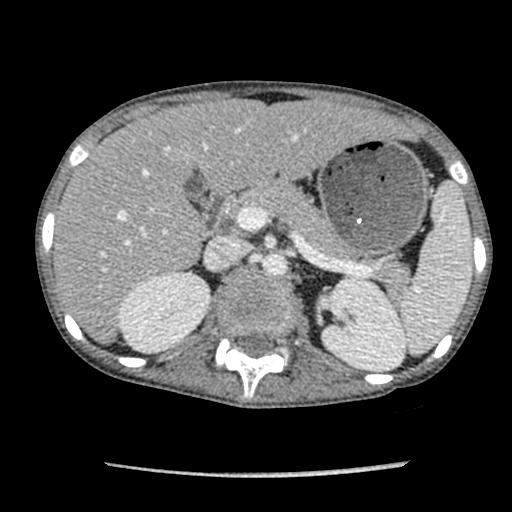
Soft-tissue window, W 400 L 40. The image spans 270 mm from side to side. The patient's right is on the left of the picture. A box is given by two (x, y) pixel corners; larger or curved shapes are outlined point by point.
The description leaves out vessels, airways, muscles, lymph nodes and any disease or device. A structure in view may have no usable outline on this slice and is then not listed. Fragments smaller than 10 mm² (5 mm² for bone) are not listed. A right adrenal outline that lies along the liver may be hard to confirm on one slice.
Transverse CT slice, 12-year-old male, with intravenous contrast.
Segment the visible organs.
Liver at outline (228, 98) (248, 98) (265, 104) (319, 100) (356, 106) (399, 119) (411, 129) (417, 140) (385, 136) (356, 139) (335, 148) (303, 177) (260, 179) (234, 189) (212, 187) (204, 171) (195, 163) (191, 165) (179, 180) (179, 193) (200, 218) (202, 244) (197, 259) (189, 267) (163, 271) (135, 284) (118, 304) (115, 340) (106, 343) (96, 341) (67, 311) (54, 279) (56, 211) (64, 187) (85, 158) (105, 138) (126, 124) (170, 106). Right kidney: outline (173, 272) (186, 272) (202, 278) (209, 287) (208, 306) (194, 329) (174, 345) (160, 352) (141, 353) (127, 343) (120, 331) (120, 306) (126, 296) (141, 283). Gallbladder at outline (194, 166) (199, 168) (203, 173) (209, 197) (209, 203) (207, 208) (201, 212) (196, 210) (188, 202) (182, 192) (181, 186) (184, 175) (188, 170). Duodenum: outline (215, 190) (224, 192) (227, 198) (223, 206) (221, 217) (216, 229) (212, 233) (206, 234) (203, 230) (204, 219) (210, 208) (210, 193). Pancreas at outline (267, 180) (280, 180) (294, 185) (318, 209) (328, 231) (343, 247) (350, 252) (375, 260) (367, 263) (356, 262) (325, 253) (257, 205) (245, 205) (237, 213) (237, 223) (248, 232) (248, 236) (238, 238) (220, 233) (219, 228) (228, 199) (252, 184); outline (388, 261) (404, 262) (409, 266) (410, 269) (410, 276) (401, 294) (397, 310) (390, 300) (385, 286) (375, 278) (375, 276) (381, 270) (384, 263). The vertebral canal is at outline (249, 333) (260, 333) (268, 338) (270, 344) (265, 352) (258, 355) (253, 355) (247, 353) (242, 349) (240, 346) (240, 340) (244, 335). The stomach is at outline (369, 139) (389, 140) (407, 148) (421, 164) (427, 184) (426, 207) (416, 232) (404, 244) (377, 255) (357, 253) (337, 239) (325, 220) (317, 187) (320, 168) (333, 153) (349, 144). Left kidney at outline (349, 277) (365, 278) (377, 285) (401, 323) (405, 335) (405, 354) (402, 362) (390, 371) (360, 369) (336, 357) (322, 344) (322, 330) (337, 318) (328, 309) (319, 307) (318, 297). Spleen: outline (448, 179) (461, 188) (469, 218) (473, 248) (471, 280) (465, 303) (453, 325) (428, 351) (416, 357) (408, 349) (400, 305) (417, 269) (422, 244) (433, 228) (431, 207) (434, 195) (439, 185). Bone at (42, 214)-(54, 249); (65, 315)-(81, 339); (70, 146)-(87, 165); (119, 358)-(144, 367); outline (224, 339) (226, 339) (229, 343) (226, 350) (227, 353) (231, 349) (236, 349) (248, 357) (255, 359) (266, 355) (277, 354) (284, 359) (284, 365) (278, 372) (269, 371) (264, 374) (258, 380) (252, 394) (250, 396) (248, 394) (245, 395) (244, 383) (240, 373) (236, 369) (229, 369) (224, 363) (219, 364) (216, 360) (217, 349); (365, 374)-(392, 384); (434, 335)-(451, 357); (450, 162)-(467, 183); (474, 238)-(485, 271). Body surface (skin) at outline (225, 80) (313, 82) (377, 94) (426, 116) (463, 155) (485, 210) (491, 235) (492, 264) (483, 300) (469, 332) (453, 357) (436, 374) (421, 383) (372, 399) (312, 407) (250, 409) (117, 379) (88, 364) (65, 342) (46, 305) (35, 256) (38, 210) (62, 156) (89, 125) (128, 100) (163, 89).